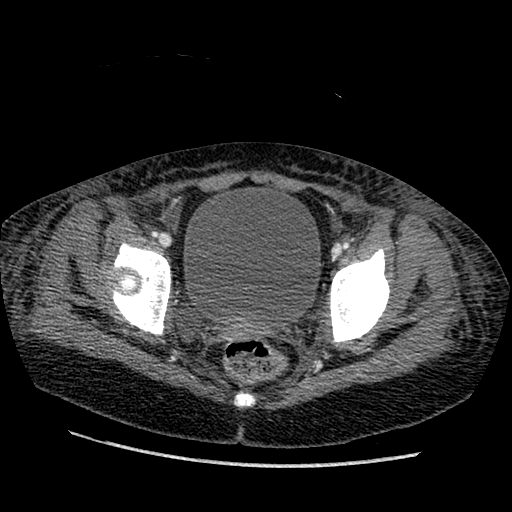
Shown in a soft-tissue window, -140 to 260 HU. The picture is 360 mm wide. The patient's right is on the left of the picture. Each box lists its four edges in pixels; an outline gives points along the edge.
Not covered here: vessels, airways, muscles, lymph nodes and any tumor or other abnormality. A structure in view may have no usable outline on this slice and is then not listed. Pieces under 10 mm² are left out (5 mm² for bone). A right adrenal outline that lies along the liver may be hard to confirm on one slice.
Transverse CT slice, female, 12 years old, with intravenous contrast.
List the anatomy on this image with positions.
Bladder: outline (242, 188) (272, 190) (297, 200) (308, 210) (317, 230) (319, 265) (312, 296) (295, 321) (276, 331) (239, 331) (211, 322) (196, 308) (185, 285) (184, 239) (191, 215) (208, 198)
Rectum: outline (246, 336) (269, 338) (284, 349) (288, 365) (281, 377) (270, 383) (255, 386) (238, 385) (232, 381) (223, 366) (224, 348) (230, 341)
Head of the right femur: left=120, top=275, right=136, bottom=293
Remaining bones: outline (123, 244) (158, 253) (168, 263) (170, 270) (169, 297) (160, 334) (146, 331) (132, 324) (124, 317) (114, 302) (114, 292) (127, 297) (138, 293) (142, 288) (143, 277) (135, 269) (127, 266) (117, 267) (114, 264); left=236, top=393, right=254, bottom=405; outline (379, 249) (384, 254) (384, 275) (389, 289) (385, 308) (372, 327) (361, 336) (335, 341) (329, 303) (332, 280) (342, 268) (354, 262) (369, 259)
Body surface (skin): outline (255, 141) (316, 148) (377, 168) (440, 204) (489, 247) (510, 283) (510, 294) (491, 354) (472, 391) (462, 402) (406, 429) (331, 447) (282, 450) (215, 445) (149, 433) (64, 401) (45, 392) (34, 382) (14, 339) (1, 296) (1, 224) (38, 198) (143, 158) (211, 144)